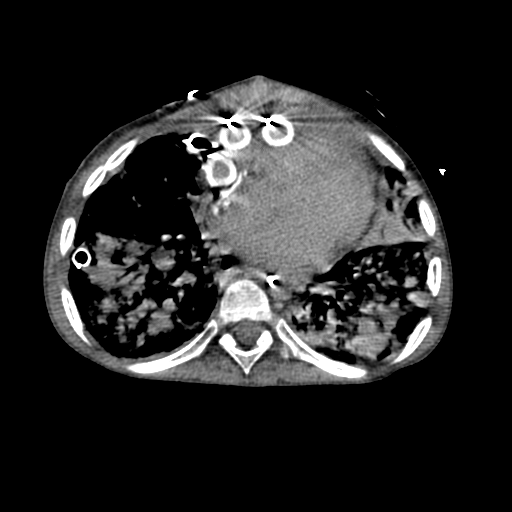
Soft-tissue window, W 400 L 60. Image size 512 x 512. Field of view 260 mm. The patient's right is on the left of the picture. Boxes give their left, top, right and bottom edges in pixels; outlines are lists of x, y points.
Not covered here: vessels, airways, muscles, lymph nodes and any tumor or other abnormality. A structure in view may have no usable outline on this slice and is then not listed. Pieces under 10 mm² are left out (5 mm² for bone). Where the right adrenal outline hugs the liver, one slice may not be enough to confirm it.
CT, axial slice, 6 y, boy, IV contrast given.
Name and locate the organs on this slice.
[{"structure": "spinal canal", "location": ["outline (247, 320) (254, 322) (258, 326) (259, 334) (254, 341) (241, 341) (236, 336) (236, 325) (240, 322)"]},
{"structure": "right lung", "location": ["outline (72, 266) (85, 275) (96, 291) (88, 309) (90, 323) (105, 325) (112, 321) (112, 329) (117, 341) (125, 346) (133, 344) (132, 348) (135, 350) (142, 346) (147, 338) (169, 332) (181, 321) (178, 310) (184, 296) (185, 285) (193, 286) (201, 276) (205, 277) (207, 286) (215, 287) (217, 293) (215, 304) (193, 335) (172, 349) (148, 355) (139, 354) (134, 357) (116, 355) (93, 336) (83, 319) (70, 286) (69, 272)", "outline (169, 134) (181, 137) (185, 151) (199, 162) (194, 176) (197, 192) (188, 192) (185, 196) (201, 243) (191, 250) (191, 267) (182, 269) (170, 283) (177, 290) (176, 296) (166, 297) (158, 303) (145, 294) (147, 275) (154, 268) (165, 276) (176, 266) (174, 250) (164, 246) (171, 237) (168, 233) (159, 237) (158, 244) (101, 231) (95, 233) (93, 242) (84, 241) (78, 245) (75, 239) (80, 218) (92, 194) (115, 175) (125, 172) (126, 160) (139, 145) (155, 136)"], "area": "37.6 cm²"},
{"structure": "left lung", "location": ["outline (406, 241) (425, 244) (427, 271) (425, 290) (419, 298) (425, 313) (402, 346) (380, 358) (386, 337) (371, 319) (362, 319) (348, 332) (336, 331) (331, 323) (318, 331) (304, 333) (296, 330) (292, 321) (304, 312) (301, 295) (307, 289) (316, 293) (328, 290) (323, 284) (312, 284) (318, 274) (352, 250)", "left=322, top=346, right=358, bottom=363"], "area": "25.7 cm²"},
{"structure": "heart", "location": ["outline (248, 106) (294, 108) (340, 125) (361, 145) (374, 175) (375, 201) (362, 233) (341, 256) (305, 279) (276, 267) (244, 266) (228, 255) (214, 236) (212, 209) (221, 182) (213, 180) (204, 170) (204, 147) (223, 116)"], "area": "59.9 cm²"},
{"structure": "esophagus", "location": ["outline (269, 269) (276, 270) (283, 275) (282, 283) (277, 288) (272, 290) (266, 289) (260, 282) (260, 277) (262, 273) (265, 270)"], "area": "1.0 cm²"},
{"structure": "bones", "location": ["left=60, top=218, right=75, bottom=252", "outline (63, 290) (66, 290) (73, 300) (81, 321) (81, 330) (83, 335) (82, 337) (75, 331) (66, 315) (62, 302)", "outline (129, 142) (133, 142) (133, 146) (127, 155) (119, 164) (109, 169) (105, 173) (102, 180) (91, 192) (85, 194) (83, 191) (84, 187) (90, 175) (97, 168) (102, 166) (114, 152)", "outline (211, 322) (215, 322) (217, 328) (213, 336) (206, 343) (201, 353) (174, 366) (152, 373) (141, 373) (131, 369) (131, 367) (135, 364) (157, 360) (180, 350) (197, 338) (204, 331) (206, 326)", "outline (240, 280) (247, 280) (251, 282) (264, 294) (270, 313) (268, 318) (252, 319) (243, 317) (237, 320) (225, 320) (221, 316) (220, 311) (228, 288) (233, 283)", "outline (265, 331) (269, 333) (272, 340) (272, 344) (255, 360) (249, 370) (247, 371) (243, 369) (236, 359) (220, 342) (221, 338) (224, 335) (229, 335) (233, 339) (235, 346) (238, 349) (246, 352) (256, 347) (258, 339)", "outline (280, 321) (284, 322) (308, 347) (315, 352) (336, 362) (358, 368) (363, 371) (363, 374) (359, 377) (343, 377) (334, 375) (296, 355) (278, 334) (277, 325)", "outline (373, 137) (378, 138) (388, 146) (401, 160) (403, 166) (398, 167) (386, 157) (374, 144) (372, 140)", "outline (425, 319) (430, 320) (430, 325) (426, 334) (412, 352) (405, 357) (399, 359) (398, 357) (406, 346) (411, 334) (416, 327)", "left=420, top=202, right=435, bottom=234", "outline (435, 258) (439, 260) (441, 265) (441, 280) (439, 288) (436, 293) (432, 292) (428, 285) (428, 268) (430, 262)"]},
{"structure": "skin surface", "location": ["outline (256, 76) (300, 86) (354, 108) (382, 127) (413, 161) (441, 217) (451, 261) (451, 310) (440, 340) (419, 361) (381, 379) (332, 385) (251, 387) (144, 379) (114, 371) (80, 354) (54, 327) (46, 307) (43, 283) (46, 242) (69, 179) (85, 156) (120, 126) (170, 102)"]}]